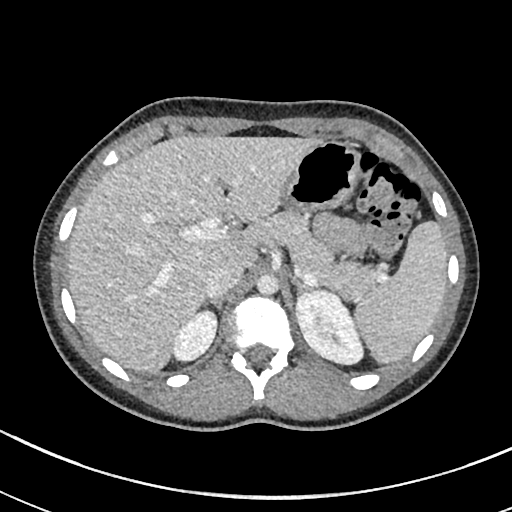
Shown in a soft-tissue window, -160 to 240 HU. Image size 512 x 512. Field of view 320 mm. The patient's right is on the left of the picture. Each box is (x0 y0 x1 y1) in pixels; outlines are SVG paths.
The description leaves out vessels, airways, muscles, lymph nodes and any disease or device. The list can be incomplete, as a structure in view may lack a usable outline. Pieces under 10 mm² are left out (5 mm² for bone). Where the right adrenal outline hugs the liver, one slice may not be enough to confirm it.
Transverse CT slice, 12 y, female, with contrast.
Structures:
The vertebral canal is at (245 345 271 367). Liver at outline M185 136L321 140L306 148L292 166L277 207L248 224L259 247L251 265L224 295L206 297L179 326L163 367L151 372L140 371L123 364L103 349L82 322L68 281L70 236L84 201L108 169L154 144Z. Spleen: outline M427 221L438 224L445 246L447 281L444 296L435 318L413 349L398 361L380 364L364 342L354 311L363 298L396 270L410 232Z. The stomach is at outline M334 140L349 142L357 152L355 179L347 197L339 205L329 209L308 211L287 206L284 203L285 187L299 160L314 146Z. Pancreas: outline M281 212H293L304 218L313 238L338 258L372 267L377 274L375 284L367 291L345 301L321 284L311 273L301 269L285 246L263 239L254 233L253 223Z. Small bowel at (312 211 368 258). The large bowel is at outline M363 150L381 156L414 180L422 192L415 219L397 254L389 261L375 253L364 225V216L354 205L360 153Z. Right adrenal at (202 300 222 311). Left adrenal at (290 276 314 295). Right kidney at (173 310 217 362). Left kidney at outline M312 291L333 293L349 312L363 348V356L358 362L342 364L327 359L316 353L304 339L297 322L296 302L302 295Z. Bone at outline M72 208H75L76 210L73 224L69 235L62 240L59 236L60 226L65 215Z; (61 289 75 322); outline M104 358L110 359L119 365L126 374L128 379L125 380L109 371L102 362Z; (104 151 117 165); (167 374 188 387); outline M253 297L267 298L279 305L285 313L289 335L293 342V346L286 356L287 365L267 380L263 389L264 396L260 399L254 398L251 382L231 362L233 355L237 352L246 361L245 367L259 376L264 370L272 368L270 362L278 351L277 348H272L261 342L245 347H240L236 342V337L240 334L236 324L235 309L240 303Z; (350 374 378 389); outline M428 335H431L433 337L432 342L424 353L415 361H413L412 358L415 349L418 344Z; (432 192 446 216); (448 256 458 282). Body surface (skin) at outline M178 96L270 102H356L391 116L424 147L455 188L469 215L479 256V283L473 311L461 340L444 366L422 389L374 417L338 429L303 431L252 423L218 431H194L148 421L117 407L95 393L69 368L48 334L36 296L33 255L42 216L65 177L106 135L140 108Z.